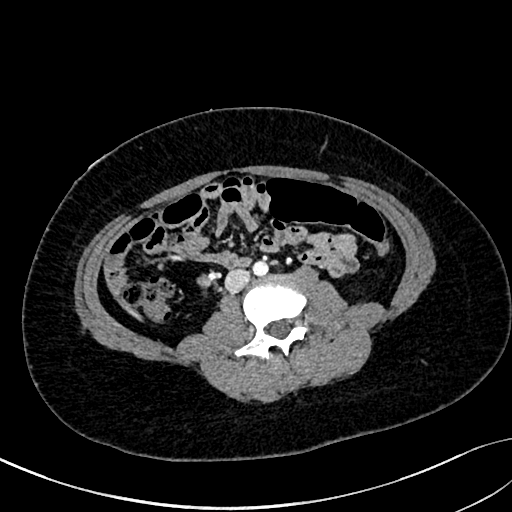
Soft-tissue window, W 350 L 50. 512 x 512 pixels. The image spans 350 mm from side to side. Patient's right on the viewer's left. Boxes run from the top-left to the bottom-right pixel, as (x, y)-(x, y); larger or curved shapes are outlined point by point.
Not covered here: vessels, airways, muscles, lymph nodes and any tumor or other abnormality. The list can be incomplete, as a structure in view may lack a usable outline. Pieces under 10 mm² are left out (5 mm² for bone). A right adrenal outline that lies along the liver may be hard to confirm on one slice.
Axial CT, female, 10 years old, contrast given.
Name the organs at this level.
Liver, small bowel and large bowel.
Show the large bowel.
At (121, 275)-(176, 324); outline (276, 176) (322, 182) (367, 202) (379, 212) (385, 222) (390, 244) (389, 253) (381, 257) (367, 240) (344, 226) (289, 223) (271, 215) (266, 181).
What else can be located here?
- Liver: outline (118, 300) (125, 303) (138, 313) (141, 316) (141, 320) (127, 311) (118, 302)
- Small bowel: outline (233, 174) (240, 177) (251, 175) (257, 182) (264, 183) (267, 210) (262, 212) (257, 203) (251, 208) (251, 214) (259, 225) (251, 232) (233, 212) (217, 237) (220, 200) (218, 197) (207, 198) (209, 220) (199, 233) (209, 237) (209, 245) (202, 251) (229, 250) (250, 258) (251, 263) (246, 267) (228, 269) (214, 262) (186, 259) (172, 251) (150, 254) (137, 242) (123, 261) (127, 280) (115, 297) (102, 272) (104, 256) (112, 243) (152, 212) (190, 192) (199, 192) (209, 182) (223, 180); outline (271, 219) (291, 226) (302, 226) (311, 233) (328, 231) (334, 234) (353, 234) (358, 243) (356, 256) (361, 263) (359, 271) (355, 274) (343, 273) (337, 279) (333, 279) (330, 277) (326, 266) (300, 261) (298, 254) (312, 245) (307, 242) (287, 245) (277, 251) (261, 251) (259, 247) (262, 237) (266, 234) (270, 235) (273, 231)
- Bone: outline (267, 285) (273, 287) (279, 285) (289, 288) (302, 295) (305, 298) (305, 304) (300, 312) (293, 317) (282, 317) (268, 322) (262, 328) (263, 332) (282, 340) (295, 327) (299, 326) (306, 329) (303, 338) (292, 341) (287, 354) (279, 346) (271, 345) (267, 349) (268, 357) (254, 354) (236, 355) (235, 352) (247, 345) (255, 337) (257, 331) (256, 327) (246, 317) (244, 299) (250, 290)
- Body surface (skin): outline (240, 106) (308, 110) (359, 126) (428, 170) (477, 217) (493, 240) (510, 277) (511, 333) (510, 341) (496, 364) (472, 390) (440, 411) (397, 427) (303, 453) (242, 461) (167, 461) (133, 455) (80, 435) (48, 407) (36, 389) (26, 363) (22, 303) (34, 255) (64, 196) (95, 161) (130, 138) (184, 116)